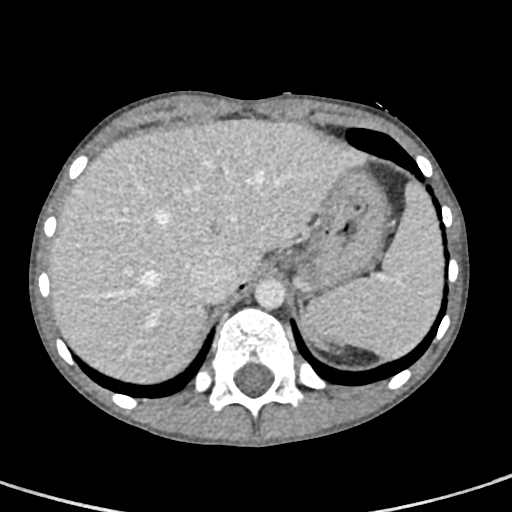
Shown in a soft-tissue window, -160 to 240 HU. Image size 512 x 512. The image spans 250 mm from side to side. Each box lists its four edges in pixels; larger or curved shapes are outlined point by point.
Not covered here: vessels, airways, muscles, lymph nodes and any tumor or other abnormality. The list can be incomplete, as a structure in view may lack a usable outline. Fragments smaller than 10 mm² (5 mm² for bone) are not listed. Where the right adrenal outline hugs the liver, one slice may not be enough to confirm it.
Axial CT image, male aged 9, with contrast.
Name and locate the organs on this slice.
| Organ or tissue | Where |
|---|---|
| Liver | outline (229, 121) (295, 124) (361, 152) (367, 159) (345, 168) (299, 234) (288, 243) (269, 248) (249, 277) (240, 280) (236, 265) (222, 256) (203, 258) (189, 267) (187, 286) (204, 306) (206, 320) (197, 349) (183, 368) (165, 379) (150, 383) (114, 377) (91, 364) (72, 347) (56, 318) (49, 264) (66, 199) (84, 171) (111, 144) (146, 134) |
| Right lung | outline (208, 339) (209, 344) (205, 356) (189, 380) (180, 389) (168, 395) (161, 395) (158, 397) (136, 397) (127, 393) (119, 393) (109, 389) (95, 381) (80, 364) (81, 362) (98, 374) (124, 384) (132, 384) (134, 386) (155, 386) (157, 384) (163, 384) (172, 380) (185, 372) (196, 359) |
| Spinal canal | left=234, top=363, right=273, bottom=397 |
| Stomach | outline (364, 163) (384, 190) (389, 203) (383, 253) (378, 262) (360, 276) (317, 294) (310, 284) (311, 273) (306, 265) (294, 270) (282, 269) (275, 262) (275, 254) (283, 248) (304, 250) (307, 247) (321, 225) (317, 211) (339, 176) |
| Left lung | outline (442, 309) (443, 312) (429, 344) (410, 365) (382, 379) (359, 385) (335, 383) (318, 374) (312, 364) (301, 353) (295, 336) (295, 331) (297, 331) (307, 351) (321, 364) (342, 372) (365, 372) (389, 362) (399, 360) (409, 354) (428, 335); outline (354, 128) (362, 128) (364, 130) (380, 132) (396, 142) (417, 165) (420, 172) (420, 178) (418, 178) (415, 173) (399, 165) (391, 159) (380, 157) (369, 151) (359, 149) (353, 145) (348, 140) (347, 132) |
| Left adrenal gland | outline (298, 296) (300, 296) (302, 301) (303, 316) (306, 326) (323, 342) (332, 347) (342, 350) (343, 351) (340, 355) (335, 355) (322, 350) (308, 338) (304, 331) (300, 317) (297, 299) |
| Pancreas | left=298, top=267, right=309, bottom=280 |
| Spleen | outline (410, 182) (419, 184) (431, 201) (443, 254) (441, 299) (430, 326) (413, 347) (393, 359) (371, 349) (330, 341) (317, 335) (306, 318) (306, 308) (312, 300) (354, 280) (386, 277) (382, 273) (383, 258) (401, 223) (407, 202) (405, 192) |
| Large intestine | left=380, top=169, right=391, bottom=189 |
| Bones | left=39, top=273, right=49, bottom=296; left=44, top=217, right=56, bottom=236; left=57, top=340, right=72, bottom=363; left=69, top=156, right=86, bottom=178; left=113, top=394, right=135, bottom=408; left=196, top=372, right=210, bottom=390; outline (246, 309) (259, 310) (274, 318) (282, 327) (293, 357) (294, 386) (302, 396) (296, 405) (269, 401) (262, 404) (254, 414) (241, 403) (229, 403) (216, 410) (210, 402) (216, 385) (213, 362) (220, 331) (230, 318) with a hole (248, 359) (259, 360) (275, 376) (271, 387) (255, 399) (244, 395) (232, 379) (234, 372); left=300, top=364, right=324, bottom=388; left=389, top=370, right=410, bottom=388; left=416, top=156, right=432, bottom=176; left=437, top=316, right=449, bottom=338; left=442, top=206, right=451, bottom=226; left=449, top=260, right=457, bottom=281 |
| Skin surface | outline (181, 90) (247, 99) (307, 94) (372, 106) (403, 123) (431, 154) (463, 218) (468, 258) (467, 295) (459, 328) (445, 356) (430, 376) (396, 405) (354, 427) (302, 441) (262, 447) (188, 443) (150, 433) (114, 417) (84, 396) (54, 364) (36, 327) (29, 293) (32, 239) (46, 197) (74, 148) (102, 119) (142, 98) |